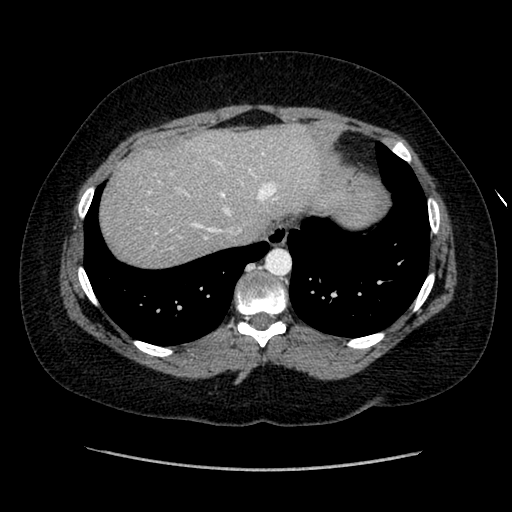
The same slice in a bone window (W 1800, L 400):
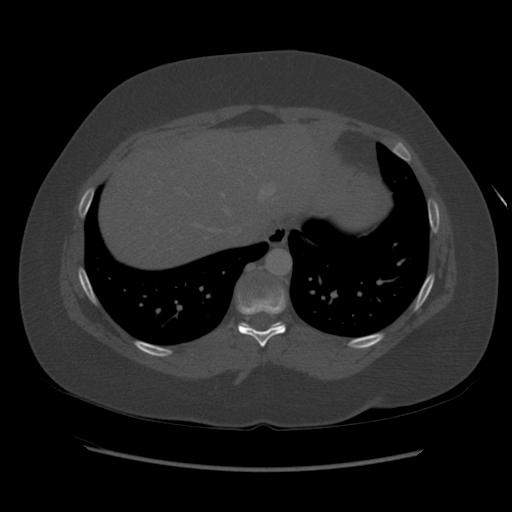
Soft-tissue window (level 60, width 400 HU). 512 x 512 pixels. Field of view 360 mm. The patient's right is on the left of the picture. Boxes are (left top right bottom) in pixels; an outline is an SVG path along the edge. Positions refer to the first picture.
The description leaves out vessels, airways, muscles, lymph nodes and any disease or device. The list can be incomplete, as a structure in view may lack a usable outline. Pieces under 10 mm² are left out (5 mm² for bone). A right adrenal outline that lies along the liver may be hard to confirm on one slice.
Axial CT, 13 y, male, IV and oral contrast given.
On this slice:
| Label | Position |
|---|---|
| Right lung | outline M98 190L97 226L103 243L114 260L138 270H168L223 250L266 243L267 250L258 259L244 265L233 286L225 314L210 331L190 341L160 345L131 335L110 316L94 292L84 266V222Z with a hole M175 299L183 308L178 316L173 318L176 311L173 303Z; 55.7 cm² |
| Liver | outline M288 123L303 124L314 134L325 184L338 186L362 178L375 180L391 197L388 211L361 229H347L326 214L310 211L291 213L274 220L255 241L218 249L164 268L132 265L119 259L110 249L100 228V202L109 179L131 155L145 148L167 146L205 130L245 131Z; 130.5 cm² |
| Spinal canal | (251 312 270 328) |
| Esophagus | (267 221 286 247); 2.0 cm² |
| Left lung | outline M378 144L407 164L423 193L429 224L427 270L416 295L388 325L357 337L327 333L307 323L292 304L290 281L294 262L288 237L293 230L301 231L303 224L311 218L325 220L341 232L359 238L379 226L391 212L394 199L380 172L376 154Z with a hole M380 278L393 281L379 286L375 281Z with a hole M334 289L338 296L329 304V293Z; 76.0 cm² |
| Bones | outline M90 188L93 189L91 201L85 214L81 216L78 210V206L82 196Z; outline M80 268L83 270L87 277L96 301L95 303L89 298L80 283L78 277V271Z; outline M136 341L165 348L170 350L171 352L164 356L152 355L142 351L134 343Z; outline M241 322H244L254 329L260 331L266 330L276 322H281L285 326V331L273 335L267 340L263 346H261L252 336L242 334L238 331L237 327Z; (238 288 285 314); (348 334 383 348); (393 142 410 161); outline M431 274L433 275L432 286L423 302L415 310L414 308L420 290L428 276Z; (428 198 441 232) |
| Skin surface | outline M276 50L330 56L388 78L421 107L463 162L487 207L497 252L495 311L481 357L458 383L432 398L408 405L375 407L335 423L302 429L266 424L224 428L197 421L138 417L73 395L47 373L36 357L20 305L18 274L24 232L48 173L94 108L130 78L182 60Z |